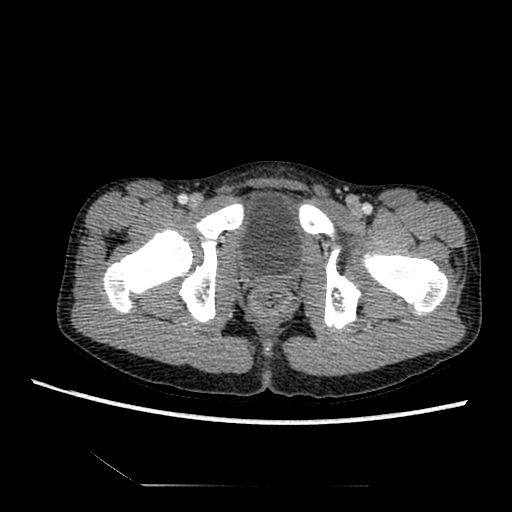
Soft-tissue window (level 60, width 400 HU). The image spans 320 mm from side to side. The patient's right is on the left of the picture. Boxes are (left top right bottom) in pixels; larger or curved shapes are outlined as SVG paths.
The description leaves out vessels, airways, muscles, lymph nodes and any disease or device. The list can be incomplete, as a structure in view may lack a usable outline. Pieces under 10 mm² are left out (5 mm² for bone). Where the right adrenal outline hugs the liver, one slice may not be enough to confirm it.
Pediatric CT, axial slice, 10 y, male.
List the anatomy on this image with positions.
| Structure | Location |
|---|---|
| Urinary bladder | outline M257 191L282 194L293 208L303 236L305 259L300 268L291 275L253 276L240 264L237 236L246 217L248 199Z; 18.8 cm² |
| Rectum | (247 282 293 329); 6.2 cm² |
| Right proximal femur | outline M167 229L178 233L191 250L192 258L187 273L137 293L130 291L128 299L131 309L125 313L117 310L110 303L104 287L105 271L123 257L148 244L157 232Z; 15.2 cm² |
| Left proximal femur | outline M369 252L377 255L418 257L432 261L439 267L447 280L442 299L432 310L426 313L418 311L400 295L380 283L368 271L362 257Z; 12.4 cm² |
| Other bones | outline M234 203L240 204L242 207L241 223L235 229L222 230L214 240L217 259L214 287L215 315L202 322L192 315L179 294L184 280L195 271L197 266L203 263L204 252L201 244L206 238L196 224L206 216Z; (299 204 333 235); outline M335 249L339 250L335 260L336 271L350 281L360 292L356 304L355 319L341 328H337L333 325L328 326L324 321L326 265L331 253Z |
| Skin surface | outline M263 160L302 164L357 184H414L449 196L471 222L480 251L481 321L473 342L457 356L391 387L350 397L315 399L285 397L269 392L246 397L206 395L155 385L102 363L62 333L56 309L68 241L80 209L98 189L125 178H200Z |